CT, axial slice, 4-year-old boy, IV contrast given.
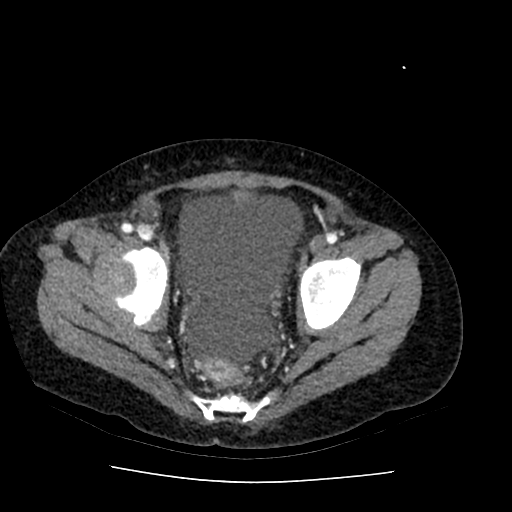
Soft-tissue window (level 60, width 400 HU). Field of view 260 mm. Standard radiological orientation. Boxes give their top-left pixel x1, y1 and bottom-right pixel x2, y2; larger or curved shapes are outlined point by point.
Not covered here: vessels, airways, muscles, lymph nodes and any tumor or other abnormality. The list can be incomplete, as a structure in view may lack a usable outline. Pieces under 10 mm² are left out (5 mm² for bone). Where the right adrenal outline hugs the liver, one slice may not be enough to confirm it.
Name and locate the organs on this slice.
Rectum at outline [208, 354, 218, 354, 225, 356, 238, 364, 250, 375, 250, 385, 235, 391, 216, 391, 212, 389, 204, 381, 199, 371, 200, 361]. Bladder: x1=231 y1=189 x2=256 y2=201. Bone at outline [143, 248, 154, 250, 163, 260, 166, 268, 166, 285, 158, 308, 145, 323, 138, 325, 134, 322, 135, 314, 120, 307, 116, 298, 123, 298, 130, 294, 136, 286, 134, 267, 123, 257, 132, 250]; outline [233, 395, 237, 396, 241, 401, 245, 402, 251, 407, 255, 407, 266, 397, 269, 399, 269, 402, 263, 405, 256, 412, 252, 419, 243, 421, 243, 418, 246, 414, 245, 411, 227, 411, 221, 409, 214, 409, 212, 412, 213, 419, 208, 419, 205, 417, 202, 409, 193, 399, 194, 397, 196, 397, 203, 400, 219, 400, 224, 396, 229, 398]; outline [346, 257, 360, 266, 352, 298, 333, 323, 326, 327, 313, 328, 307, 322, 301, 300, 302, 276, 308, 268, 318, 262]. The body surface (skin) is at outline [211, 138, 276, 141, 327, 156, 383, 189, 425, 229, 451, 266, 462, 314, 462, 342, 457, 364, 448, 381, 434, 396, 329, 439, 296, 447, 244, 451, 189, 446, 153, 437, 117, 417, 66, 401, 34, 380, 19, 351, 1, 300, 1, 243, 118, 164, 170, 144].